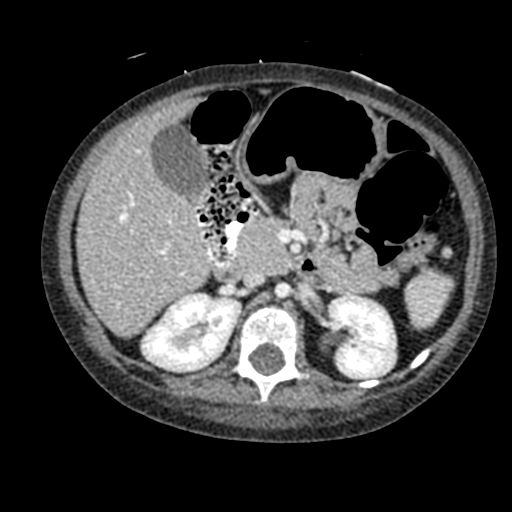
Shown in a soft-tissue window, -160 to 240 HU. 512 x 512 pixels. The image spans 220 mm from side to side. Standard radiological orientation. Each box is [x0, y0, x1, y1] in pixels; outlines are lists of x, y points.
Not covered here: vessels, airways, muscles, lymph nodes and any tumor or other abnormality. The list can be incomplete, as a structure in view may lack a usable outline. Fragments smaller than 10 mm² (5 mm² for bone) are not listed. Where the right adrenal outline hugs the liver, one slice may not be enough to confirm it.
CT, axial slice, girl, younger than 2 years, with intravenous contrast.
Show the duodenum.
Outline 252,223 256,224 257,228 253,237 251,251 246,260 245,271 238,280 232,283 227,283 222,280 222,277 238,261 239,258 237,245 238,233 244,225; [294, 254, 341, 289]; 3.6 cm².
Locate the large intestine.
Outline 225,87 242,88 253,105 251,117 231,156 241,181 265,214 245,221 237,229 236,259 217,279 201,245 194,210 208,176 189,131 188,116 212,90; outline 394,116 428,139 449,177 451,191 445,219 436,232 428,235 429,241 416,249 404,251 377,270 372,251 356,239 352,206 355,190 380,159 380,123; 33.3 cm².
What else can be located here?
Spinal canal: [250, 345, 283, 374]
Liver: outline 193,98 199,100 188,111 152,133 147,156 155,178 191,206 198,244 209,271 203,282 169,299 135,332 121,337 96,313 82,285 77,251 82,198 101,162 130,127 161,108; 34.0 cm²
Gallbladder: outline 177,122 184,127 189,135 205,173 203,184 193,202 164,184 155,174 150,161 150,142 156,132; 5.5 cm²
Spleen: [404, 269, 455, 328]; [442, 247, 452, 258]; 4.3 cm²
Stomach: outline 300,82 310,82 349,96 361,102 377,118 379,156 358,182 336,181 296,169 269,184 254,183 244,175 240,153 248,133 272,98; 19.9 cm²
Pancreas: outline 261,222 271,228 282,242 291,261 292,270 284,274 267,276 262,282 247,287 244,284 243,279 247,272 248,260 254,251 255,241; 3.4 cm²
Small intestine: outline 306,172 332,183 355,186 349,206 352,236 370,253 375,272 387,269 405,253 425,248 437,235 435,244 425,254 427,259 414,265 410,271 400,269 397,288 383,283 380,290 370,293 353,293 344,289 342,274 313,253 315,240 305,232 291,211 292,185; 12.2 cm²
Right kidney: outline 195,292 205,292 214,298 237,300 241,304 237,320 222,352 211,363 185,373 162,369 142,355 140,339 170,304; 10.5 cm²
Left kidney: outline 341,296 370,298 383,306 389,314 397,337 397,352 395,365 387,373 372,378 354,379 347,377 336,367 334,355 338,347 351,348 358,344 358,331 330,317 327,313 329,302; 7.7 cm²
Bones: outline 271,307 285,310 295,322 297,337 294,367 300,376 278,381 263,401 256,382 250,377 242,376 236,368 240,363 241,339 245,323 257,311 with a hole 266,341 277,345 283,351 286,361 286,364 277,373 270,376 259,374 247,360 248,354 258,344; [411, 350, 428, 367]
Skin surface: outline 255,61 294,62 347,70 394,88 433,113 456,135 473,158 487,188 495,223 497,261 493,296 483,328 464,361 432,396 403,417 369,433 319,442 264,443 199,435 155,421 123,405 90,376 62,336 46,298 41,271 41,237 46,207 64,165 85,136 121,104 165,80 205,66